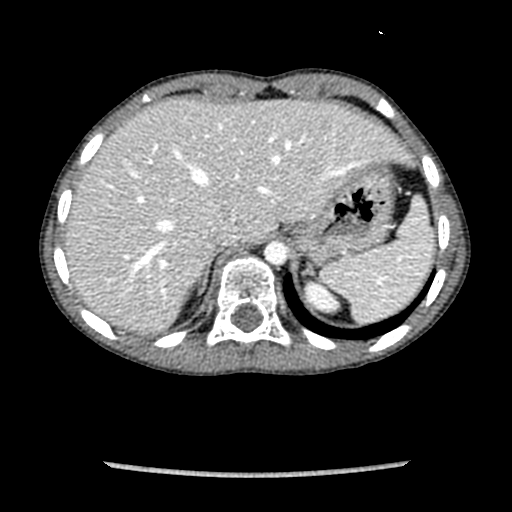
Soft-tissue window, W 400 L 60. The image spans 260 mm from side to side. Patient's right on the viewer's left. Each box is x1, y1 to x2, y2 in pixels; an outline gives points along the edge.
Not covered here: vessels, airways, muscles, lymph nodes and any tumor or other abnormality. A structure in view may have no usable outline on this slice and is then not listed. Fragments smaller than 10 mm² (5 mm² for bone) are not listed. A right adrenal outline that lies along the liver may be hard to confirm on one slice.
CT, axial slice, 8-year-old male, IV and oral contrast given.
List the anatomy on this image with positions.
- Liver: outline [184, 95, 240, 100, 340, 100, 369, 113, 394, 131, 413, 155, 415, 166, 387, 159, 372, 161, 344, 177, 307, 219, 287, 224, 273, 237, 220, 248, 207, 262, 165, 333, 130, 333, 100, 317, 76, 291, 68, 268, 66, 227, 78, 182, 106, 139, 148, 104]
- Spinal canal: x1=233 y1=303 x2=261 y2=331
- Stomach: outline [378, 161, 385, 161, 391, 166, 395, 180, 391, 225, 381, 244, 318, 264, 282, 237, 287, 227, 303, 224, 315, 216, 344, 179]
- Left lung: outline [287, 277, 290, 278, 295, 295, 307, 313, 318, 322, 332, 328, 340, 330, 361, 330, 399, 316, 403, 313, 405, 316, 400, 323, 387, 331, 368, 337, 334, 337, 330, 335, 324, 335, 305, 325, 292, 310, 284, 293, 284, 282]
- Left adrenal gland: x1=301 y1=261 x2=316 y2=276
- Left kidney: x1=306 y1=283 x2=338 y2=312
- Spleen: outline [416, 194, 427, 209, 435, 239, 427, 274, 407, 305, 371, 323, 358, 324, 354, 320, 351, 301, 324, 284, 321, 270, 335, 262, 393, 243]
- Skeleton: x1=54 y1=248 x2=69 y2=283; x1=58 y1=190 x2=72 y2=222; x1=80 y1=134 x2=102 y2=163; outline [83, 310, 91, 312, 107, 323, 115, 337, 113, 339, 106, 337, 88, 325, 82, 317, 81, 313]; x1=156 y1=332 x2=184 y2=347; outline [249, 257, 266, 264, 273, 276, 275, 313, 289, 337, 289, 343, 283, 344, 270, 339, 244, 342, 229, 338, 210, 345, 207, 338, 220, 311, 218, 296, 223, 269, 231, 261] with a hole [247, 301, 256, 304, 264, 317, 261, 324, 249, 333, 243, 332, 230, 322, 230, 314, 235, 306]; x1=305 y1=330 x2=333 y2=349; outline [400, 326, 407, 326, 408, 330, 399, 340, 383, 349, 377, 351, 370, 350, 370, 348, 383, 335]; x1=376 y1=99 x2=393 y2=116; x1=422 y1=156 x2=439 y2=186; x1=426 y1=270 x2=445 y2=305; x1=438 y1=216 x2=449 y2=248
- Outer skin contour: outline [301, 68, 346, 72, 379, 87, 420, 130, 443, 164, 465, 216, 470, 258, 463, 283, 442, 316, 416, 340, 383, 359, 315, 375, 234, 373, 197, 376, 168, 373, 120, 357, 82, 334, 59, 310, 46, 286, 39, 259, 39, 236, 56, 179, 85, 134, 131, 93, 164, 76, 208, 69, 275, 74]